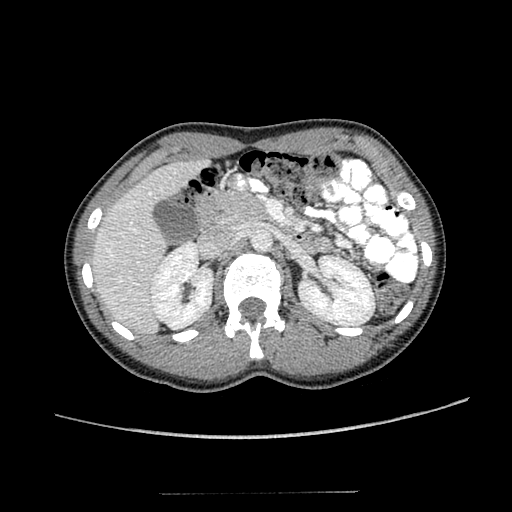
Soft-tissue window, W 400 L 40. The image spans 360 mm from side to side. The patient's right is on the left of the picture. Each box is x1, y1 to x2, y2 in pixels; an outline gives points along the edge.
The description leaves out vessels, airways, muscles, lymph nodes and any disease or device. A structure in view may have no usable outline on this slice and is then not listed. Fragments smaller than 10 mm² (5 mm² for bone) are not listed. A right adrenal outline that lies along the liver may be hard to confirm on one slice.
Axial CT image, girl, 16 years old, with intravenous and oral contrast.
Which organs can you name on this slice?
Spinal canal, liver, gallbladder, pancreas, duodenum, small intestine, large intestine, right kidney and left kidney.
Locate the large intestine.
Outline [209, 164, 216, 165, 221, 171, 221, 177, 218, 183, 216, 185, 204, 188, 198, 194, 193, 204, 190, 206, 183, 205, 175, 201, 173, 197, 174, 192, 189, 178]; outline [253, 148, 300, 156, 318, 156, 329, 153, 337, 160, 338, 165, 335, 172, 322, 175, 314, 181, 309, 203, 299, 207, 280, 195, 260, 175, 245, 173, 238, 168, 238, 156]; outline [380, 269, 384, 270, 391, 278, 407, 284, 409, 286, 409, 289, 401, 306, 393, 315, 390, 316, 382, 315, 377, 305, 374, 276, 376, 272].
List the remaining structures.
Spinal canal: outline [248, 297, 259, 298, 264, 305, 262, 313, 255, 318, 247, 317, 243, 314, 240, 308, 241, 301]
Liver: outline [192, 160, 205, 160, 206, 163, 172, 191, 158, 197, 149, 209, 165, 246, 153, 268, 148, 288, 157, 328, 152, 332, 138, 331, 120, 322, 100, 295, 93, 272, 94, 243, 105, 216, 127, 192, 158, 168]
Gallbladder: outline [159, 199, 168, 199, 181, 207, 190, 208, 197, 213, 199, 217, 198, 231, 193, 239, 178, 243, 170, 243, 166, 240, 151, 214, 152, 206]
Pancreas: outline [230, 191, 245, 192, 255, 196, 265, 207, 269, 219, 245, 221, 237, 219, 228, 210, 222, 200, 222, 195]
Duodenum: outline [209, 190, 217, 190, 223, 208, 223, 212, 214, 223, 209, 226, 205, 226, 202, 223, 200, 211, 196, 206, 198, 198, 203, 193]
Small intestine: outline [236, 172, 261, 180, 266, 185, 268, 192, 255, 193, 241, 189, 224, 189, 227, 179]; outline [301, 231, 307, 231, 316, 236, 329, 238, 332, 242, 334, 251, 330, 253, 307, 250, 296, 240, 296, 235]; outline [350, 158, 361, 159, 367, 164, 374, 179, 385, 188, 391, 203, 407, 218, 418, 258, 417, 271, 411, 282, 392, 275, 383, 266, 372, 264, 361, 246, 335, 225, 303, 213, 304, 208, 319, 200, 319, 181, 336, 176, 341, 170, 342, 159]
Right kidney: outline [187, 242, 194, 243, 198, 249, 197, 266, 199, 268, 208, 266, 213, 272, 211, 304, 203, 315, 189, 325, 171, 330, 157, 318, 154, 312, 150, 293, 151, 281, 163, 256]
Left kidney: outline [324, 255, 343, 258, 358, 267, 366, 276, 373, 291, 375, 309, 372, 316, 362, 325, 342, 326, 330, 323, 312, 313, 301, 303, 298, 285, 302, 278, 313, 279, 324, 291, 335, 286, 320, 269, 318, 259]
Bones: outline [86, 263, 89, 265, 92, 272, 93, 280, 90, 287, 88, 287, 84, 283, 81, 272, 84, 264]; outline [97, 208, 101, 211, 102, 214, 100, 220, 94, 228, 90, 228, 87, 224, 88, 219, 92, 212]; outline [115, 321, 128, 329, 134, 337, 129, 340, 118, 333, 113, 328, 112, 325, 112, 322]; outline [189, 329, 193, 329, 197, 332, 197, 334, 190, 340, 186, 342, 180, 342, 173, 338, 174, 334]; outline [247, 253, 268, 257, 280, 274, 280, 299, 277, 313, 284, 323, 282, 330, 279, 331, 273, 326, 264, 326, 267, 319, 263, 313, 266, 304, 258, 297, 251, 295, 244, 298, 237, 308, 241, 314, 239, 322, 242, 325, 247, 322, 252, 332, 258, 323, 260, 324, 258, 345, 263, 354, 261, 358, 250, 357, 251, 336, 243, 328, 235, 330, 233, 337, 228, 337, 225, 333, 229, 316, 229, 308, 223, 294, 227, 269, 239, 256]; outline [339, 327, 357, 327, 361, 329, 361, 333, 355, 336, 344, 335, 336, 330]; x1=395 y1=301 x2=412 y2=322; outline [403, 192, 408, 193, 413, 198, 415, 206, 412, 209, 408, 210, 398, 203, 397, 197]; outline [422, 242, 425, 242, 431, 250, 432, 255, 429, 265, 426, 265, 422, 259]
Skin surface: outline [315, 118, 350, 120, 378, 132, 400, 154, 433, 200, 443, 228, 445, 269, 433, 309, 414, 339, 373, 373, 326, 389, 302, 389, 267, 377, 254, 377, 220, 391, 194, 393, 143, 379, 118, 364, 82, 322, 70, 295, 64, 268, 68, 228, 90, 189, 130, 148, 167, 126, 185, 122, 267, 126]